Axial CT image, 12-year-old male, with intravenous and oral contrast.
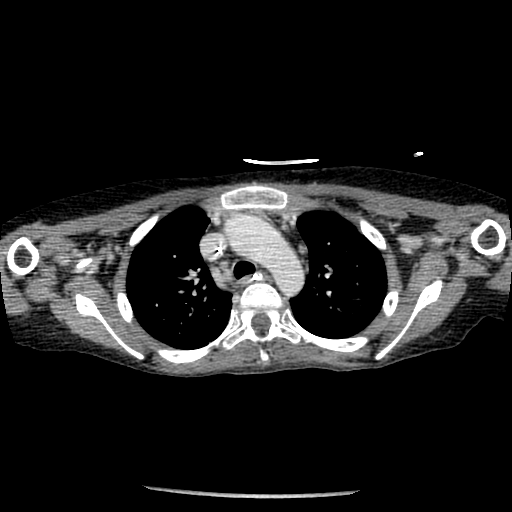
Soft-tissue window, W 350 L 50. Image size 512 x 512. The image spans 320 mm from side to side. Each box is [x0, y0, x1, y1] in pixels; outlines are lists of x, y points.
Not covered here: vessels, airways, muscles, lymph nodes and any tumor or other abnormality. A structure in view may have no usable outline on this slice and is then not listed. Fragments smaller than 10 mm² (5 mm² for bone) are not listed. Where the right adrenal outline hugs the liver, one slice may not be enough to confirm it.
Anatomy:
The right lung is at outline 192,206 208,218 197,244 199,254 216,287 231,296 231,307 225,326 214,339 200,347 186,349 156,338 142,326 128,297 126,279 132,254 150,231 174,211 with a hole 198,267 200,281 195,286 191,280 180,279 188,269. The esophagus is at [245, 269, 271, 283]. Spinal canal: [252, 312, 269, 331]. The left lung is at outline 309,212 332,213 341,217 375,247 383,261 385,294 381,305 363,328 346,337 317,335 304,328 292,310 290,302 304,288 310,272 308,246 297,225 298,219 with a hole 325,263 334,270 327,280 323,276. The bones are at [7, 237, 38, 274]; outline 77,294 89,298 94,303 112,331 129,348 143,356 139,358 130,353 117,341 102,322 95,316 81,314 76,307 75,297; [117, 293, 131, 321]; outline 155,216 157,218 154,224 147,232 138,241 133,244 130,244 130,239 134,232 143,223; outline 232,310 237,312 236,316 239,321 237,326 238,328 242,326 241,314 245,310 253,311 250,325 258,339 254,341 246,338 227,348 224,346 222,338 217,344 211,345 207,349 207,352 200,358 188,362 176,363 166,359 160,354 160,350 197,350 206,347 216,340 224,331 230,321; [221, 186, 286, 208]; [240, 283, 281, 307]; [260, 351, 267, 360]; outline 271,310 275,310 279,314 279,322 281,324 288,324 291,322 286,312 286,310 288,310 293,319 303,329 320,338 339,340 363,337 366,339 366,341 363,345 353,351 337,351 322,347 312,341 307,341 302,336 300,336 299,340 295,343 285,337 280,336 262,340 269,333 271,320 268,312; outline 362,221 364,221 374,228 381,235 385,243 384,248 378,247 362,232 360,226 360,223; outline 438,280 441,282 441,288 436,300 430,302 420,309 399,339 380,358 376,358 376,356 387,347 406,326 423,289; [383, 291, 398, 315]; [471, 219, 505, 255]. Skin surface at outline 352,166 389,168 446,178 475,186 500,198 510,214 511,229 510,298 504,310 478,323 451,347 382,367 348,371 289,369 259,374 177,377 133,369 85,353 34,349 20,343 12,332 1,298 1,225 26,210 66,196 138,180.